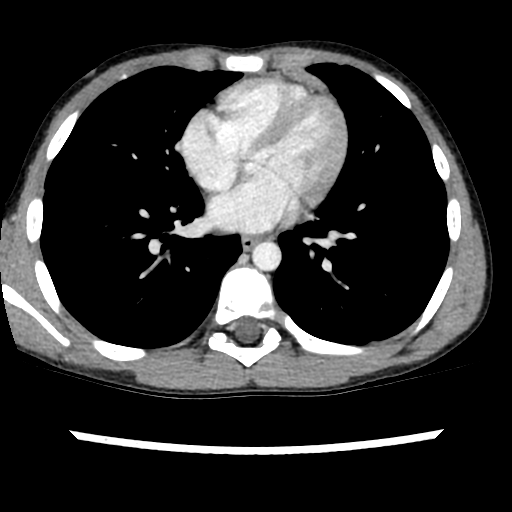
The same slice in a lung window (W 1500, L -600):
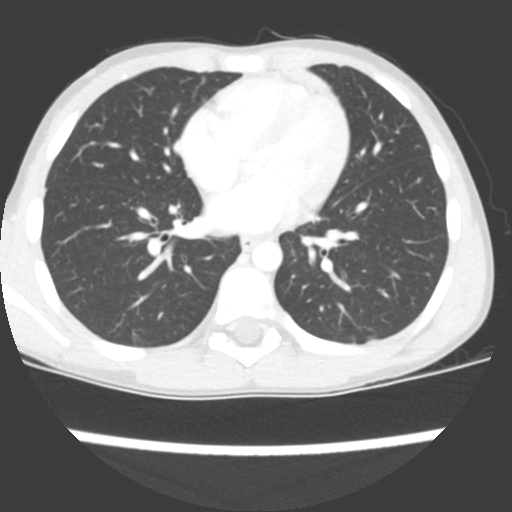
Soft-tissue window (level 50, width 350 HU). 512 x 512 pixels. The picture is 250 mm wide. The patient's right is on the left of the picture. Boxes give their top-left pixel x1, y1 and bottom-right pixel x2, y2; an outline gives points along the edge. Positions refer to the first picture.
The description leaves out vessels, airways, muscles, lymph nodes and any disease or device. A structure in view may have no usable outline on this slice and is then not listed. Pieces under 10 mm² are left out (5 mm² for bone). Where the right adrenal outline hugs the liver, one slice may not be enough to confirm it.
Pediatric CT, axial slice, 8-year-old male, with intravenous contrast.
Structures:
- Right lung: outline [163, 66, 193, 72, 236, 72, 239, 76, 217, 90, 193, 112, 173, 144, 173, 151, 180, 156, 187, 176, 201, 197, 201, 212, 186, 222, 176, 217, 170, 228, 150, 237, 143, 231, 135, 231, 120, 239, 131, 242, 147, 238, 147, 250, 155, 258, 139, 273, 138, 280, 145, 278, 164, 260, 172, 268, 172, 246, 168, 245, 163, 250, 166, 242, 162, 238, 165, 235, 188, 240, 237, 236, 241, 250, 221, 276, 209, 310, 190, 333, 168, 345, 137, 347, 103, 339, 68, 310, 44, 260, 40, 239, 46, 178, 80, 117, 113, 86] with a hole [139, 207, 148, 210, 152, 217, 149, 220, 141, 218, 137, 214]
- Heart: outline [249, 78, 283, 80, 327, 97, 339, 108, 346, 130, 343, 161, 312, 214, 293, 225, 258, 233, 225, 231, 210, 225, 206, 219, 204, 194, 182, 154, 184, 134, 198, 111, 229, 87]
- Spinal canal: x1=235 y1=317 x2=260 y2=342
- Esophagus: x1=242 y1=236 x2=258 y2=251
- Left lung: outline [315, 64, 350, 66, 366, 74, 406, 108, 425, 136, 433, 166, 445, 191, 447, 256, 431, 296, 421, 312, 401, 330, 364, 343, 343, 343, 309, 333, 282, 308, 274, 292, 274, 277, 282, 263, 279, 236, 321, 219, 318, 211, 338, 180, 350, 146, 344, 109, 329, 85, 309, 69] with a hole [329, 229, 354, 231, 358, 238, 342, 239, 338, 246, 328, 251, 314, 245, 316, 258, 310, 263, 301, 237, 322, 237] with a hole [323, 255, 332, 261, 334, 273, 350, 287, 349, 291, 320, 268]
- Thymus: outline [289, 69, 300, 70, 312, 76, 326, 86, 326, 91, 322, 93, 302, 83, 286, 78, 283, 75, 283, 73]
- Bones: outline [3, 284, 9, 286, 19, 294, 62, 336, 67, 339, 69, 343, 67, 345, 61, 343, 31, 314, 6, 300, 4, 298, 2, 291]; x1=26 y1=199 x2=42 y2=241; outline [38, 261, 42, 262, 45, 266, 57, 295, 59, 304, 58, 310, 56, 312, 45, 299, 37, 281, 35, 274, 35, 264]; outline [74, 113, 76, 113, 75, 121, 68, 136, 56, 154, 49, 159, 47, 157, 47, 149, 51, 139, 62, 123, 70, 115]; x1=94 y1=341 x2=144 y2=360; outline [270, 328, 273, 328, 278, 333, 280, 337, 278, 344, 275, 348, 263, 355, 249, 366, 245, 365, 238, 359, 225, 352, 212, 349, 208, 343, 209, 339, 215, 333, 222, 333, 225, 335, 225, 341, 227, 343, 232, 343, 239, 348, 258, 348, 263, 345, 263, 339]; x1=216 y1=268 x2=273 y2=324; x1=226 y1=56 x2=262 y2=71; outline [286, 317, 289, 317, 301, 330, 315, 338, 336, 344, 351, 346, 358, 348, 361, 351, 353, 354, 328, 354, 310, 351, 304, 348, 297, 338, 285, 326]; outline [377, 76, 381, 76, 395, 84, 407, 96, 410, 105, 408, 107, 403, 104, 377, 79]; outline [448, 268, 451, 268, 452, 270, 452, 277, 445, 295, 433, 315, 422, 327, 417, 330, 417, 327, 422, 319, 426, 307, 444, 272]; x1=433 y1=145 x2=449 y2=179; x1=447 y1=199 x2=460 y2=240
- Skin surface: outline [293, 40, 344, 44, 380, 58, 411, 80, 443, 121, 477, 194, 491, 250, 489, 303, 473, 332, 440, 358, 414, 371, 351, 389, 315, 395, 252, 393, 202, 398, 148, 395, 67, 375, 26, 353, 17, 343, 1, 304, 1, 211, 38, 128, 59, 97, 104, 61, 134, 48, 170, 43, 244, 47]